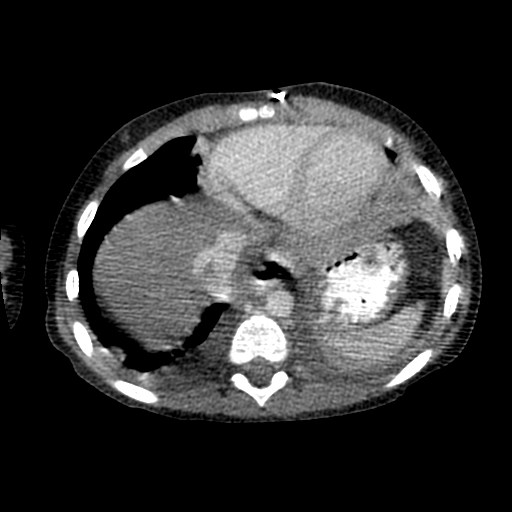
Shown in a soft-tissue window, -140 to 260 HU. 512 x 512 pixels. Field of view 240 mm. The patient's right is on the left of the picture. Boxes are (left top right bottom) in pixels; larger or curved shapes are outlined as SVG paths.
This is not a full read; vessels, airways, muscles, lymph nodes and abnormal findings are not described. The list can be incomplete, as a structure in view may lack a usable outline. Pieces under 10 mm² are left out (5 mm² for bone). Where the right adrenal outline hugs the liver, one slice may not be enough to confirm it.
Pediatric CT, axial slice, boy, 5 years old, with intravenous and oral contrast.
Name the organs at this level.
Right lung, liver, heart, spinal canal, esophagus, stomach and spleen.
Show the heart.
Outline M258 123L334 124L366 132L377 140L383 151L381 177L365 204L346 219L310 233L295 234L277 229L220 195L209 172L214 144L233 130Z.
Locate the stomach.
Outline M388 231L402 240L409 259L405 289L391 311L364 325L328 326L309 318L302 308L300 284L322 266Z.
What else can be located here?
Right lung: outline M177 138H191L193 141L186 156L193 163L194 172L190 181L175 193L169 192L145 201L123 213L104 232L95 249L89 279L91 298L100 321L97 326L90 319L80 297L78 261L88 229L110 189L132 168Z; (195 312 216 339)
Liver: outline M396 162L408 164L425 187L429 209L423 215L392 225L341 255L321 262L298 263L275 255H257L251 261L238 295L205 307L192 331L174 347L153 350L140 345L115 324L96 301L93 289L96 253L113 228L143 206L185 194L210 192L277 232L289 236L315 234L339 226L359 212L374 195L384 171Z
Spinal canal: (246 358 272 383)
Esophagus: (250 256 297 285)
Spleen: outline M417 297L425 301L421 322L402 351L388 361L374 364L349 361L336 355L314 336L318 331L346 333L371 328L391 317L409 300Z
Bones: (66 270 78 299); (73 322 92 356); (77 202 97 236); outline M117 381L127 382L146 389L151 392L156 399L153 402H144L133 398L120 391L114 385V383Z; (124 148 146 168); (230 315 286 363); outline M280 371L284 372L287 376L285 383L272 393L262 405H260L247 392L237 387L232 379V377L238 373L245 377L251 386L258 389H262L269 386L273 376Z; (241 106 273 119); outline M426 350H430L431 354L427 361L419 370L399 383L390 386L388 385L413 359Z; (414 165 440 197); (444 284 461 316); (446 229 463 267)
Skin surface: (1 225 27 307); outline M309 82L354 88L401 110L428 134L455 174L473 220L481 259L479 306L473 328L461 351L447 364L384 405L310 420L257 423L182 420L131 407L93 387L76 372L50 339L42 281L44 256L55 221L86 164L120 127L164 104L203 93L265 90Z